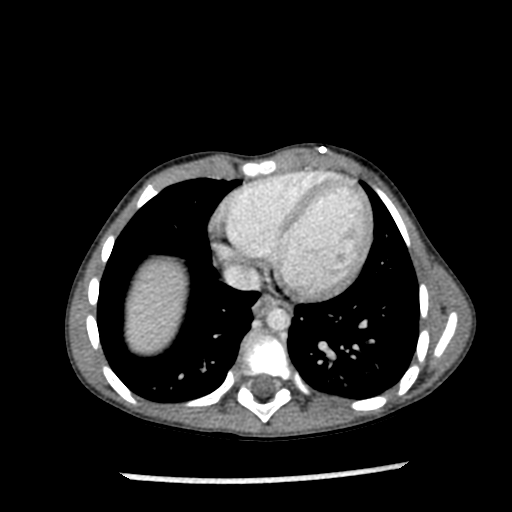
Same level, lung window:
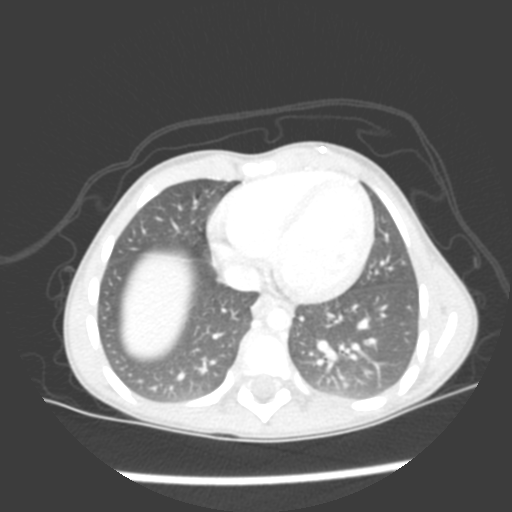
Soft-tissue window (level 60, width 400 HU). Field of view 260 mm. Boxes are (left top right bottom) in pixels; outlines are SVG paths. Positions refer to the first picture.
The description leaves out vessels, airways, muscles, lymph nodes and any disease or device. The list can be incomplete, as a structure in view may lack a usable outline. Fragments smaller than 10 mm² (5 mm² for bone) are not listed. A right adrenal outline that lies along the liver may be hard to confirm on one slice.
CT, axial slice, 7 y, female, IV and oral contrast given.
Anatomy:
Right lung: outline M197 177L239 180L238 186L222 199L209 220L211 262L225 283L240 290L256 291L259 297L252 308L251 326L222 383L194 399L157 403L131 391L105 358L96 319L100 279L117 236L133 214L166 186Z with a hole M157 256L172 257L183 265L188 277V290L184 313L172 340L161 351L142 355L134 352L126 341L125 304L139 268Z; (158 304 167 313)
Liver: outline M154 255L182 259L189 279V289L181 324L170 343L157 353L138 355L126 343V299L137 269Z
Heart: outline M313 168L343 174L361 187L371 211L372 238L357 275L342 291L324 300L298 302L250 268L227 267L218 263L209 240V221L218 205L242 184L286 171Z
Vertebral canal: (253 375 275 397)
Esophagus: (254 296 271 313)
Left lung: outline M370 192L389 213L405 245L417 283V338L413 352L399 378L374 393L352 387L350 380L337 367V377L330 374L322 384L320 379L314 384L308 382L294 364L288 349L297 307L336 298L362 273L374 243V209Z with a hole M364 317L370 318L369 327L359 330L356 325Z with a hole M368 337L376 339L375 346L363 343Z with a hole M317 339H325L334 349L340 343L348 346L355 341L367 357L359 356L355 361L342 357L327 374L324 365L313 363L322 355L315 347Z
Bone: (86 315 98 348); (88 278 98 304); (101 236 113 261); outline M104 367H107L127 388L135 402L134 403L123 398L109 383L103 372Z; (137 185 156 206); outline M229 372L232 373L233 382L229 388L219 397L217 401L208 405H188L190 402L207 396L219 388L225 381Z; outline M242 387L246 388L250 392L253 397V400L258 404H266L273 401L275 395L282 389H286L289 392V399L282 404L264 422L255 413L238 400V393Z; (243 161 275 175); (246 337 289 378); (295 374 307 392); (352 397 385 410); outline M377 190L383 192L397 210L408 234V245L389 209Z; (398 366 418 394); (417 331 429 361); (420 285 428 316); outline M453 312L456 315V325L453 334L441 354L437 356L435 355L434 351L446 328L448 319Z
Body surface (skin): outline M300 143L328 144L354 152L376 166L397 188L473 305L475 332L459 365L427 396L379 422L329 435L278 441L167 429L130 415L93 394L78 378L68 356L66 307L80 265L124 196L148 172L181 156L207 151L258 154Z